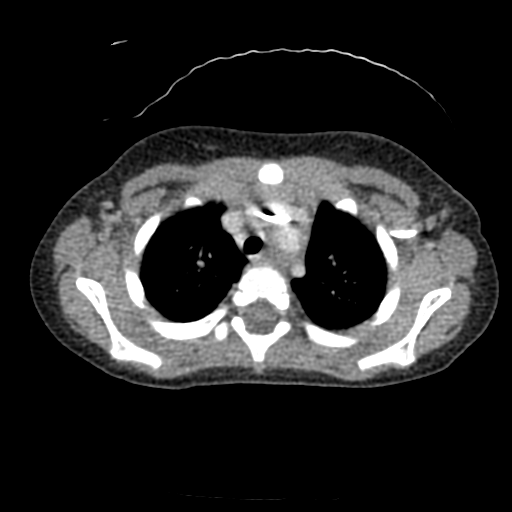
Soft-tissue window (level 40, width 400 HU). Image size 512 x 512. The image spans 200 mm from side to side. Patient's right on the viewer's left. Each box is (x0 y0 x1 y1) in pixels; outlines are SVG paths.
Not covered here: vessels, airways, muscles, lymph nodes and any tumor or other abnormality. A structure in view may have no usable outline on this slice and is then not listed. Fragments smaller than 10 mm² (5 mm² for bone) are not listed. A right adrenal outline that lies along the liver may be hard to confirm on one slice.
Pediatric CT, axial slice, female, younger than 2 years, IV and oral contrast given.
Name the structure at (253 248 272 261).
Esophagus.
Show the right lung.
Outline M210 204L221 207L220 228L230 236L244 261L238 277L209 312L196 319L176 320L162 313L146 294L142 281L144 255L156 231L166 221Z.
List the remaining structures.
Spinal canal: (245 302 276 331)
Left lung: outline M323 202L353 217L372 235L386 270L383 295L375 310L347 327H328L313 320L292 287V282L306 273V252L316 214Z
Thymus: (256 187 295 202)
Bones: outline M79 277L91 279L102 287L107 304V310L115 328L123 337L135 346L156 355L161 361L156 368L147 363L132 359H119L112 355L110 351L112 348L110 332L102 316L90 300L78 289L76 280Z; (125 270 144 307); (134 215 159 253); outline M221 309L225 310V312L215 324L217 326L222 323L226 325V334L221 339H218L216 337L215 326L204 335L188 339H174L167 338L162 335L154 328L151 323L153 321L167 323L196 322Z; outline M236 316L241 318L244 325V329L249 334H270L274 331L275 327L281 321L286 322L289 325V329L268 346L264 352L263 359L261 361H256L253 358L248 345L231 324L233 318Z; (233 267 288 310); (259 165 281 183); (306 325 355 346); (336 198 356 213); outline M446 287L449 288L451 292L450 297L431 313L415 336L413 345L414 359L411 362L405 365L396 362H387L363 369L360 368L358 362L361 359L381 352L397 343L408 334L415 322L420 304L428 292Z; (373 287 399 324); (377 226 397 268)
Skin surface: outline M187 125L268 132L361 131L388 138L413 152L460 192L477 214L498 279L496 306L485 329L454 361L435 373L402 383L366 388L269 384L156 388L114 377L70 351L42 320L31 292V265L42 236L68 199L130 146L155 132Z